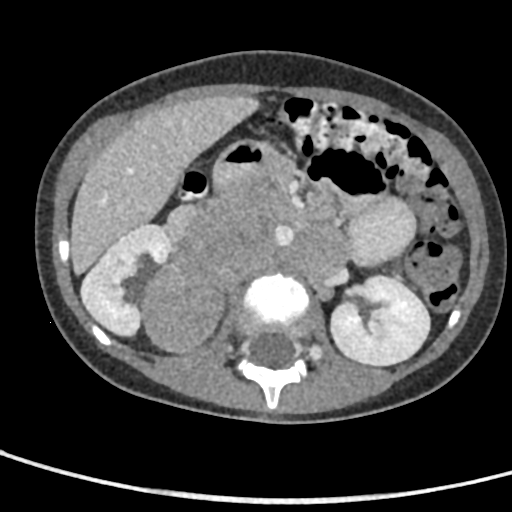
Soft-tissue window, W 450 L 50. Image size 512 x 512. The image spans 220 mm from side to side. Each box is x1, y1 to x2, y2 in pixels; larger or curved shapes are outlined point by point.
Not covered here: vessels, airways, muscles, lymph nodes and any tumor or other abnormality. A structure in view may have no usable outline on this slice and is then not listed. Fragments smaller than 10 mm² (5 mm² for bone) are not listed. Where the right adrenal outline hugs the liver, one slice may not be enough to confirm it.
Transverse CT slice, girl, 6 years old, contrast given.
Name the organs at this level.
Vertebral canal, liver, pancreas, duodenum, small bowel, large bowel, right kidney and left kidney.
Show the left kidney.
Outline [374, 276, 385, 276, 404, 285, 421, 302, 429, 317, 428, 331, 419, 348, 409, 357, 388, 365, 369, 364, 348, 357, 337, 346, 331, 332, 332, 314, 340, 304, 353, 304, 364, 325, 370, 313, 380, 307, 364, 292, 366, 281].
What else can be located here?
- Vertebral canal: x1=249 y1=331 x2=293 y2=363
- Liver: outline [230, 96, 253, 98, 258, 106, 187, 163, 156, 213, 123, 233, 85, 270, 76, 274, 72, 262, 74, 205, 82, 181, 98, 156, 127, 128, 151, 114, 187, 102]
- Pancreas: x1=269 y1=145 x2=294 y2=187
- Duodenum: x1=212 y1=139 x2=270 y2=192; outline [271, 191, 273, 191, 283, 202, 294, 210, 311, 210, 327, 205, 335, 209, 335, 214, 330, 218, 317, 220, 282, 219, 272, 210, 268, 204, 268, 197]
- Small bowel: outline [330, 147, 354, 149, 370, 158, 380, 169, 389, 191, 400, 197, 413, 215, 415, 232, 397, 257, 369, 268, 353, 261, 347, 233, 349, 213, 335, 192, 320, 193, 305, 174, 305, 167, 312, 156]
- Large bowel: x1=178 y1=169 x2=210 y2=200; outline [288, 96, 346, 104, 392, 118, 412, 129, 427, 144, 450, 182, 449, 191, 459, 208, 462, 225, 451, 238, 463, 255, 458, 269, 460, 290, 447, 312, 432, 311, 420, 289, 405, 273, 404, 257, 420, 225, 405, 195, 385, 177, 380, 166, 355, 147, 337, 145, 316, 150, 306, 160, 291, 129, 263, 122, 263, 113, 272, 112]
- Right kidney: outline [145, 225, 156, 225, 163, 230, 169, 240, 169, 251, 161, 263, 156, 262, 148, 252, 140, 253, 135, 261, 136, 271, 119, 282, 123, 289, 123, 301, 134, 305, 140, 315, 135, 332, 122, 336, 105, 328, 88, 312, 81, 298, 81, 285, 92, 267, 110, 247, 131, 231]
- Bone: x1=60 y1=241 x2=68 y2=258; x1=93 y1=328 x2=108 y2=343; outline [243, 361, 270, 370, 284, 370, 291, 367, 298, 361, 301, 361, 304, 364, 305, 372, 297, 381, 286, 384, 279, 392, 276, 405, 274, 407, 270, 407, 267, 403, 266, 396, 261, 386, 257, 382, 248, 378, 240, 369, 240, 364]; x1=245 y1=274 x2=307 y2=323; x1=448 y1=312 x2=459 y2=328
- Body surface (skin): outline [246, 50, 314, 54, 391, 79, 443, 110, 461, 128, 481, 157, 510, 233, 507, 238, 507, 271, 510, 271, 510, 276, 495, 321, 479, 350, 453, 378, 431, 393, 386, 411, 326, 423, 265, 424, 217, 417, 157, 403, 120, 389, 91, 369, 56, 326, 38, 276, 34, 218, 43, 171, 62, 137, 93, 104, 128, 83, 193, 60]